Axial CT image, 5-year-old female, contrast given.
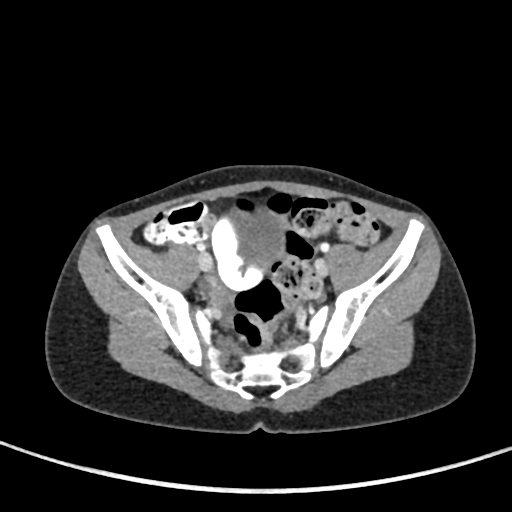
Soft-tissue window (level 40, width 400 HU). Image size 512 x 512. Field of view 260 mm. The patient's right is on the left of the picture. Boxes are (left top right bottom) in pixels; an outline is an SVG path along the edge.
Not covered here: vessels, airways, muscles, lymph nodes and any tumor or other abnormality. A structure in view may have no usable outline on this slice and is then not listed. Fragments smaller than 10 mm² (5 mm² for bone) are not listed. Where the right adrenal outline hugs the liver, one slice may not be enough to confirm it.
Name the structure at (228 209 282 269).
Urinary bladder.
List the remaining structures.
- Small intestine: outline M222 214L225 215L235 232L237 255L254 268L263 270L264 272L257 282L242 289H233L226 285L217 272V263L211 247V237L212 231Z; (233 197 259 214)
- Large intestine: (143 202 215 246); outline M277 192L333 201L355 200L377 220L379 237L376 243L364 246L342 239L334 227L327 235L316 238L312 242L315 255L311 265L322 280L321 293L317 297L303 299L292 312L281 318L273 331L250 313L236 309L234 296L264 279L280 254L284 241L283 224L263 204L270 194Z
- Rectum: (231 313 271 350)
- Bones: outline M104 225L110 227L121 248L142 271L154 280L178 291L187 302L188 315L201 352L199 365L185 358L172 341L151 304L114 269L96 231Z; (196 311 209 343); outline M309 343L314 348L313 366L305 371L309 373V379L296 387L288 389L277 398L271 396L281 388L279 384H260L257 382L253 385H243L241 388L252 396L247 399L236 391L219 385L211 376L215 370L210 365L211 360L208 356L210 348L216 352L214 359L218 368L228 375L242 373L246 366L244 357L272 353H285L277 367L285 373L297 374L303 370L304 360L301 355L290 352Z; outline M323 307H327V314L324 325L317 338L314 341H310V322L318 311Z; outline M412 219L421 223L423 228L409 263L372 300L341 354L329 365L323 366L320 357L323 340L335 311L338 296L367 281L383 267L397 249Z
- Skin surface: outline M235 165H298L327 170L407 200L430 217L459 270L475 329L471 376L452 402L412 421L363 431L315 436L267 432L218 436L168 431L108 419L75 404L57 388L45 356L46 320L60 272L84 228L101 212L118 203L200 172Z